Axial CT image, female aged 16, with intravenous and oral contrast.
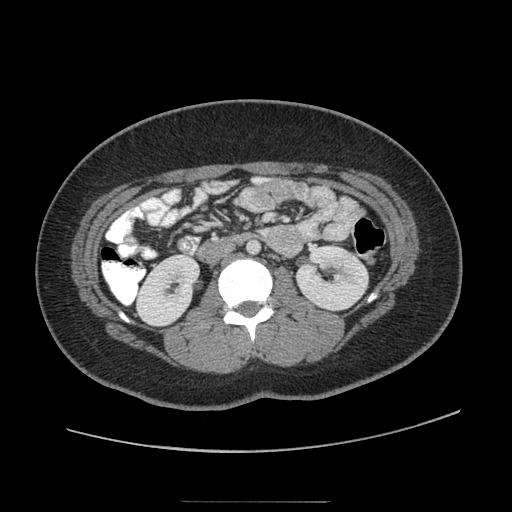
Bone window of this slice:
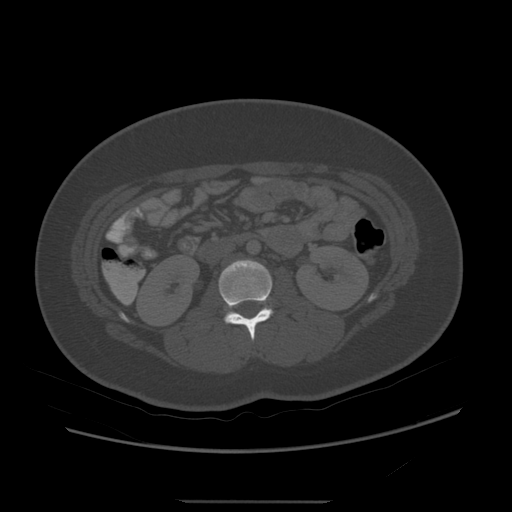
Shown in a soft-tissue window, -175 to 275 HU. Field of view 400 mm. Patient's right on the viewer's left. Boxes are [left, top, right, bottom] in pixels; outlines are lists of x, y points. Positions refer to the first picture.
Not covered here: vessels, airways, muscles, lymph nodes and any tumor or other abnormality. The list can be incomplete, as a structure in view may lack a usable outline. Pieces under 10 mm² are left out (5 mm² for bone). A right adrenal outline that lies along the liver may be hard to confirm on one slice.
Structures:
Spinal canal: outline 245,301 252,301 258,305 258,309 254,314 250,316 245,316 239,312 238,306
Small intestine: outline 235,179 239,180 235,185 219,194 210,194 199,207 169,227 155,227 148,225 142,219 137,219 132,226 131,234 142,245 158,252 157,256 151,260 143,259 138,253 122,255 118,246 105,236 109,226 122,213 149,198 181,188 183,195 173,206 177,209 191,203 198,184 209,180; outline 194,235 201,237 195,253 189,254 180,251 177,248 176,241 178,239; outline 253,176 286,178 310,186 327,187 338,198 344,195 354,199 365,212 353,219 345,239 310,240 297,254 285,257 270,247 260,235 247,239 243,234 277,224 299,222 314,210 296,198 286,199 260,213 235,204 238,193 254,184 251,179; 56.8 cm²
Large intestine: outline 103,245 109,245 115,248 122,258 131,257 137,259 145,267 145,274 138,283 132,302 128,305 123,305 114,296 104,279 100,266 100,247; outline 366,216 369,217 376,226 383,228 385,230 385,242 376,251 370,263 363,260 355,252 354,238 351,233 352,226 355,220; 17.7 cm²
Right kidney: outline 174,254 189,256 198,264 198,276 192,287 191,299 183,313 173,322 166,325 149,325 143,321 136,309 138,292 153,268; 19.7 cm²
Left kidney: outline 326,245 337,246 351,253 363,265 368,275 365,291 353,305 346,309 329,310 316,305 304,295 296,279 299,268 310,262 311,253; 21.4 cm²
Bones: [120, 312, 128, 321]; outline 239,259 250,259 260,263 269,272 272,285 268,296 262,302 255,300 246,302 245,300 242,303 240,302 235,306 229,307 219,292 218,280 223,269; outline 265,307 270,307 272,313 267,319 259,322 256,325 255,335 253,339 249,336 249,332 244,325 227,323 224,320 226,314 229,311 236,312 246,318 252,318; [368, 294, 375, 301]
Skin surface: outline 239,99 283,100 334,110 380,130 405,148 431,176 455,222 461,245 459,298 447,326 424,352 399,369 354,389 311,400 264,397 218,411 169,409 99,383 63,353 46,324 38,300 38,238 48,208 66,177 107,138 162,112 205,102